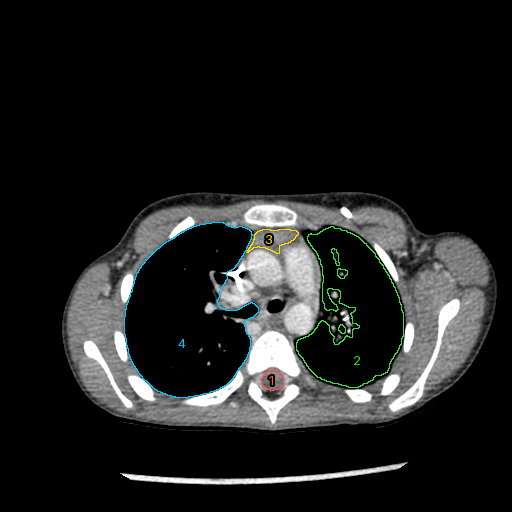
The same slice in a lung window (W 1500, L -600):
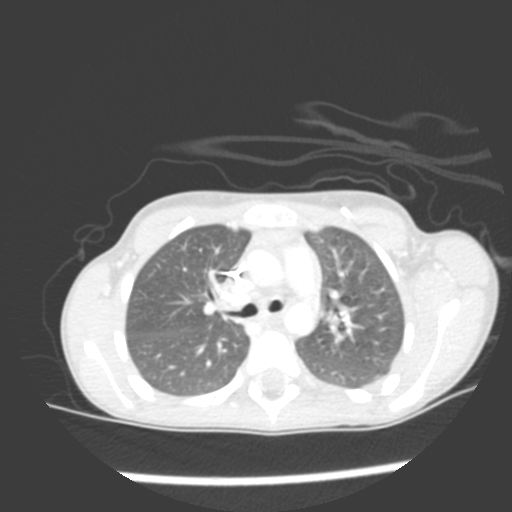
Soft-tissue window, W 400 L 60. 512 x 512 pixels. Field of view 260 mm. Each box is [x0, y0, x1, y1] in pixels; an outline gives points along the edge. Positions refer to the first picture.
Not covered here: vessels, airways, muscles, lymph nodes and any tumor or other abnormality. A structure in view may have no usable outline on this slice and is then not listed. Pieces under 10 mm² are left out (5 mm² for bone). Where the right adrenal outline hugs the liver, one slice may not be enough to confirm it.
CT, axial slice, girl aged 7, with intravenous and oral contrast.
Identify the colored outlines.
1: vertebral canal
2: left lung
3: thymus
4: right lung
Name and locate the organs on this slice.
The vertebral canal is at [261, 370, 283, 390]. Right lung: outline 211,222 242,226 252,234 238,263 226,273 218,305 226,310 236,310 252,302 258,307 258,312 244,323 250,338 249,352 233,378 209,393 175,397 154,389 133,365 124,334 126,304 136,273 157,248 188,228. Left lung at outline 330,226 358,236 375,253 395,287 403,312 401,344 387,372 358,387 317,377 296,350 297,340 310,334 321,320 329,325 335,344 346,335 351,337 352,329 359,326 352,323 350,314 355,308 339,303 340,292 337,289 329,288 327,292 338,309 324,308 322,267 307,236; [338, 324, 345, 333]. The thymus is at [246, 229, 298, 253]. Esophagus: [267, 315, 283, 329]. Bone at outline 86,341 91,341 95,344 120,392 131,402 132,405 130,407 127,407 116,393 107,374 101,365 95,359 89,357 86,354 83,347; [114, 331, 127, 361]; [120, 274, 133, 301]; [128, 375, 154, 400]; [169, 217, 194, 237]; outline 238,372 240,372 242,376 242,381 240,385 221,402 216,404 210,404 207,406 192,405 186,403 186,401 191,398 210,394 227,386 235,378; [245, 205, 296, 226]; [247, 331, 299, 376]; outline 252,382 255,383 260,389 260,397 271,402 280,399 284,395 286,387 289,385 293,384 297,386 298,393 278,411 276,414 275,421 272,422 267,412 248,392 250,384; [346, 389, 370, 402]; outline 375,244 377,244 390,259 397,273 397,280 394,279 379,256 375,249; [381, 374, 399, 395]; outline 454,299 459,301 459,308 457,313 448,322 444,329 436,358 423,384 422,394 413,403 393,411 389,406 390,404 404,394 418,380 429,363 438,339 439,312 447,303; [404, 323, 414, 351]. The body surface (skin) is at outline 193,192 365,192 391,200 423,230 456,232 469,237 486,254 496,280 495,309 481,348 450,388 413,415 388,425 342,425 278,434 182,430 140,425 104,411 83,392 66,357 62,318 68,296 85,268 116,243 143,209 163,198.